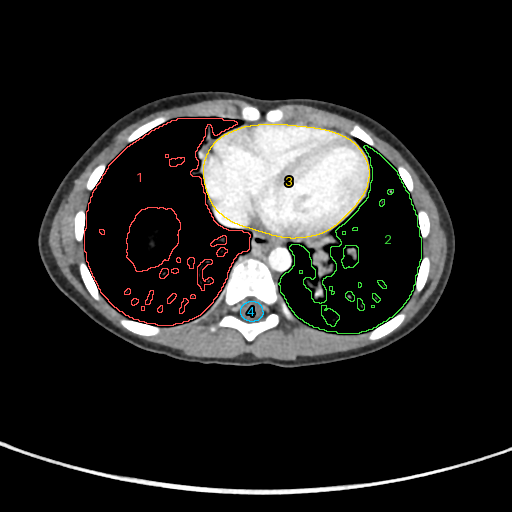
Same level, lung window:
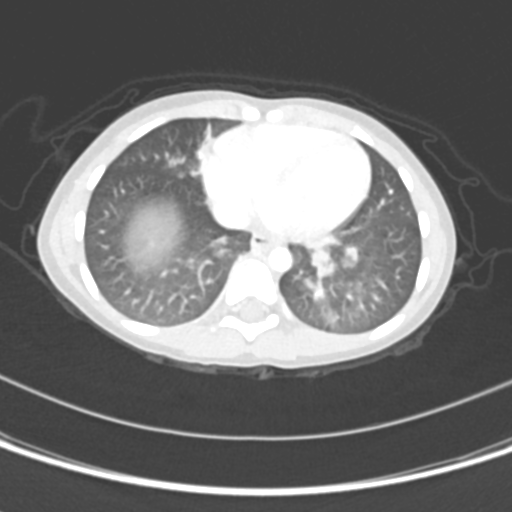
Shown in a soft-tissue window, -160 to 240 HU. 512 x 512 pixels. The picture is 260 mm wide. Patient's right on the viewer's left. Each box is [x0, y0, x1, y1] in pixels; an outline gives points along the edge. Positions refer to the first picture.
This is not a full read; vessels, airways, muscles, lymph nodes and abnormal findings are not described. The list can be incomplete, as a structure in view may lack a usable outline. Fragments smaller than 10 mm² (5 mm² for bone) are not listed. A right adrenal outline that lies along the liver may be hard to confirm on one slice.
Transverse CT slice, girl, 5 years old, with contrast.
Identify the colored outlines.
1: right lung
2: left lung
3: heart
4: spinal canal
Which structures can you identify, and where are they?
- Spinal canal: outline 248,301 255,301 261,305 263,314 258,320 249,321 241,316 240,308 244,303
- Right lung: outline 177,118 222,118 237,122 217,135 207,125 205,136 195,152 197,168 190,173 201,178 205,203 213,219 229,230 248,232 249,249 233,260 221,290 200,315 182,323 157,325 125,315 100,292 86,261 84,230 90,197 108,165 127,146 with a hole 148,207 170,208 174,212 180,223 178,242 167,260 137,271 126,256 126,239 135,216 with a hole 223,235 226,237 224,244 210,244 with a hole 205,259 212,262 202,269 202,278 204,281 210,277 213,281 205,284 202,290 197,283 197,267
- Left lung: outline 364,145 379,153 397,171 409,193 421,237 421,259 413,290 392,317 366,331 337,333 313,327 298,318 288,306 278,283 294,264 289,246 299,244 309,252 315,269 315,277 306,277 303,283 315,302 326,299 322,280 336,269 330,247 341,243 335,230 358,209 370,189 372,168 with a hole 346,245 358,248 358,261 345,268 341,260 with a hole 322,305 326,306 325,310 329,308 339,316 333,326 321,314
- Heart: outline 258,124 325,129 345,136 358,146 368,164 367,187 356,205 336,225 316,235 281,237 234,223 215,209 203,178 208,150 224,134
- Esophagus: [251, 235, 272, 247]
- Bones: [74, 211, 84, 240]; [80, 264, 98, 299]; [87, 166, 103, 189]; [122, 320, 158, 335]; outline 158,118 162,118 163,121 135,139 128,139 133,132 138,128; outline 271,314 275,314 277,316 277,323 274,326 260,332 251,340 248,340 239,330 233,327 220,325 220,322 226,316 232,316 242,322 249,324 265,321 267,317; outline 250,259 256,260 266,266 275,286 276,298 273,302 267,303 254,295 247,295 239,301 229,304 226,301 226,291 234,268 238,264; [243, 107, 258, 119]; [267, 110, 282, 122]; [351, 126, 372, 144]; [370, 314, 404, 339]; [399, 168, 413, 190]; [417, 258, 429, 290]; [419, 212, 429, 236]
- Skin surface: outline 193,92 228,92 271,100 330,102 355,110 392,133 434,183 453,229 453,260 449,277 427,316 397,340 356,357 292,367 225,365 186,361 138,347 97,323 72,302 50,277 39,249 42,220 58,186 92,143 120,118 155,100